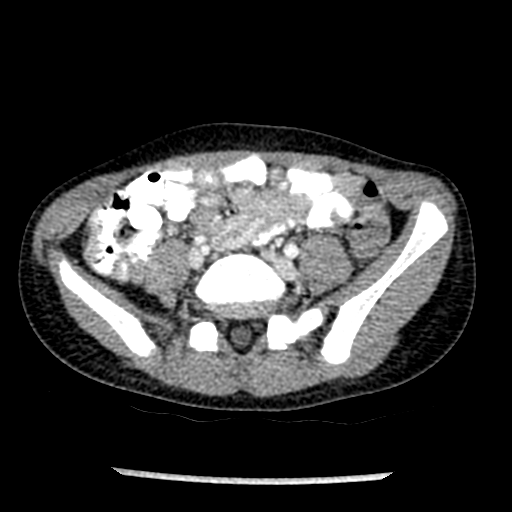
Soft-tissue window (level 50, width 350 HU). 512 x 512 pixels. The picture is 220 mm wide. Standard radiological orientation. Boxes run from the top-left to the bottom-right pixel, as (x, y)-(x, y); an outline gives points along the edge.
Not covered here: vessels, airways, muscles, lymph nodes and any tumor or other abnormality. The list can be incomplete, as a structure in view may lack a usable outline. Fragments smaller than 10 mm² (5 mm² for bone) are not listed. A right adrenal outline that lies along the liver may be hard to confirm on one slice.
Transverse CT slice, 4-year-old female, with intravenous and oral contrast.
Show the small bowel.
Outline (249, 153) (276, 164) (334, 170) (342, 191) (353, 206) (345, 228) (339, 233) (293, 228) (261, 246) (223, 251) (214, 249) (202, 235) (172, 237) (151, 251) (141, 278) (135, 281) (133, 241) (138, 231) (131, 220) (130, 196) (126, 187) (151, 170) (222, 166); area 30.1 cm².
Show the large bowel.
Outline (113, 188) (125, 191) (129, 204) (127, 220) (134, 230) (134, 235) (129, 241) (132, 268) (128, 276) (120, 281) (97, 277) (87, 268) (81, 256) (86, 219) (98, 199); outline (341, 172) (350, 172) (374, 180) (387, 191) (393, 205) (395, 221) (389, 236) (384, 245) (373, 254) (358, 255) (348, 247) (346, 230) (355, 213) (355, 207) (343, 188) (340, 179); area 13.0 cm².
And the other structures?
- Bone: outline (63, 261) (91, 287) (139, 322) (144, 333) (154, 345) (146, 355) (139, 355) (131, 350) (107, 320) (65, 285) (60, 273) (60, 264); outline (202, 322) (211, 323) (217, 332) (215, 350) (198, 351) (189, 343) (191, 329) (195, 325); outline (238, 254) (251, 255) (263, 261) (283, 282) (284, 290) (274, 299) (268, 298) (259, 301) (253, 299) (246, 303) (204, 301) (196, 293) (196, 288) (202, 277) (218, 260); outline (315, 308) (320, 311) (322, 316) (322, 320) (318, 325) (307, 333) (299, 335) (294, 341) (287, 343) (284, 349) (273, 349) (269, 346) (270, 343) (267, 338) (267, 331) (268, 322) (272, 317) (278, 315) (285, 316) (293, 324) (296, 324) (303, 313); outline (423, 203) (431, 203) (436, 207) (444, 217) (447, 229) (384, 289) (356, 332) (348, 357) (336, 364) (328, 362) (321, 350) (340, 307) (374, 284) (397, 260) (410, 239)
- Body surface (skin): outline (209, 122) (306, 128) (428, 166) (447, 177) (459, 191) (467, 209) (476, 269) (471, 312) (450, 350) (426, 371) (395, 387) (288, 412) (216, 411) (168, 403) (90, 379) (52, 354) (32, 329) (19, 292) (20, 247) (35, 208) (56, 187) (93, 166) (168, 132)